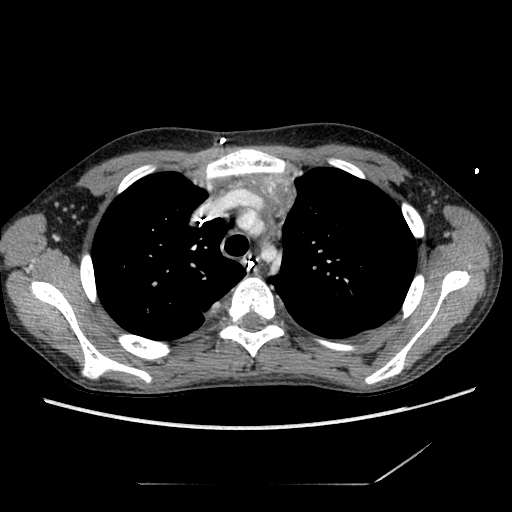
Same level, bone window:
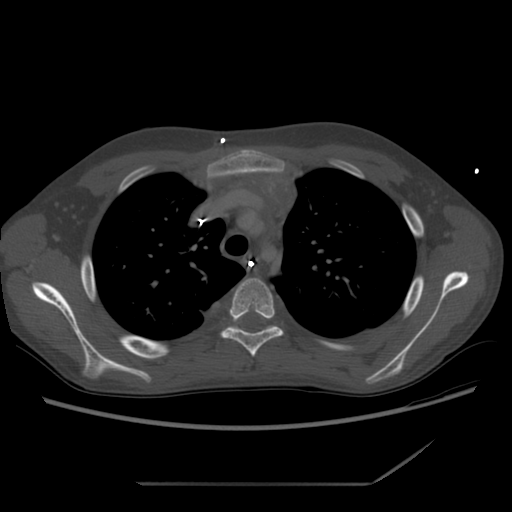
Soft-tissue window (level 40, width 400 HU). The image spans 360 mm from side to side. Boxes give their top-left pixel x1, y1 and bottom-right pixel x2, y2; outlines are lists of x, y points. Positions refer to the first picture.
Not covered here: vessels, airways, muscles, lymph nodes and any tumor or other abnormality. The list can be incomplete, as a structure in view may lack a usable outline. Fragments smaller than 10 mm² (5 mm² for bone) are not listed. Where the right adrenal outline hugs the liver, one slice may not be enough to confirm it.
Axial CT, 14-year-old male, with intravenous and oral contrast.
Structures:
Right lung: outline [161, 172, 176, 172, 205, 191, 206, 197, 189, 214, 187, 225, 200, 228, 205, 222, 220, 218, 225, 223, 225, 232, 218, 242, 218, 250, 225, 259, 236, 262, 245, 271, 229, 290, 204, 311, 200, 310, 203, 320, 198, 327, 173, 339, 151, 339, 125, 329, 100, 300, 92, 260, 94, 237, 109, 206, 135, 182] with a hole [193, 243, 198, 245, 194, 252, 189, 248] with a hole [197, 268, 206, 273, 207, 282, 201, 278]
Thymus: outline [254, 174, 286, 174, 291, 178, 295, 196, 285, 212, 278, 215, 269, 202, 259, 192, 250, 187, 235, 186, 220, 191, 215, 191, 244, 175]
Vertebral canal: x1=240 y1=312 x2=263 y2=331
Esophagus: x1=241 y1=251 x2=264 y2=273
Left lung: outline [317, 168, 342, 170, 378, 188, 395, 203, 415, 241, 415, 268, 399, 308, 377, 326, 366, 327, 344, 337, 325, 337, 301, 325, 287, 309, 271, 281, 282, 273, 282, 229, 298, 196, 296, 181] with a hole [342, 275, 350, 281, 350, 287, 354, 293, 352, 296, 341, 278]
Bone: outline [36, 281, 48, 283, 62, 294, 70, 305, 82, 334, 103, 356, 120, 364, 145, 372, 150, 377, 149, 381, 146, 381, 138, 375, 111, 368, 104, 370, 95, 377, 86, 375, 84, 373, 84, 352, 78, 337, 60, 310, 54, 305, 44, 302, 36, 297, 31, 288, 32, 283]; x1=80 y1=256 x2=95 y2=301; outline [143, 166, 148, 166, 149, 169, 153, 169, 137, 178, 124, 189, 119, 191, 118, 189, 122, 180, 128, 174]; x1=119 y1=335 x2=168 y2=359; x1=206 y1=149 x2=284 y2=179; outline [272, 325, 276, 325, 283, 331, 283, 333, 280, 336, 273, 337, 264, 342, 257, 349, 254, 355, 252, 355, 239, 342, 230, 338, 223, 338, 220, 335, 220, 333, 228, 326, 236, 326, 244, 331, 254, 333, 261, 331, 268, 326]; x1=229 y1=279 x2=274 y2=321; x1=320 y1=340 x2=351 y2=350; outline [333, 160, 341, 160, 355, 166, 363, 174, 363, 177, 355, 175, 341, 167, 334, 165, 330, 162]; outline [452, 271, 465, 271, 469, 276, 468, 282, 464, 286, 452, 290, 445, 295, 439, 305, 439, 308, 434, 318, 406, 352, 402, 368, 393, 375, 368, 383, 366, 381, 366, 378, 382, 368, 402, 350, 429, 319, 440, 297, 442, 282, 446, 275] with a hole [392, 364, 394, 364, 395, 366, 386, 374, 381, 376, 380, 374]; outline [404, 204, 411, 207, 419, 216, 423, 224, 422, 235, 416, 236, 410, 229, 402, 211, 402, 207]; outline [420, 275, 423, 278, 424, 282, 422, 295, 413, 311, 405, 317, 403, 310, 404, 301, 412, 282, 417, 276]
Body surface (skin): outline [316, 122, 361, 128, 399, 146, 480, 212, 499, 237, 501, 277, 489, 311, 469, 338, 424, 376, 402, 387, 372, 395, 350, 395, 307, 385, 268, 384, 194, 389, 155, 396, 103, 394, 87, 391, 63, 377, 15, 333, 1, 294, 1, 228, 49, 184, 91, 153, 119, 137, 149, 128, 178, 127, 223, 132]